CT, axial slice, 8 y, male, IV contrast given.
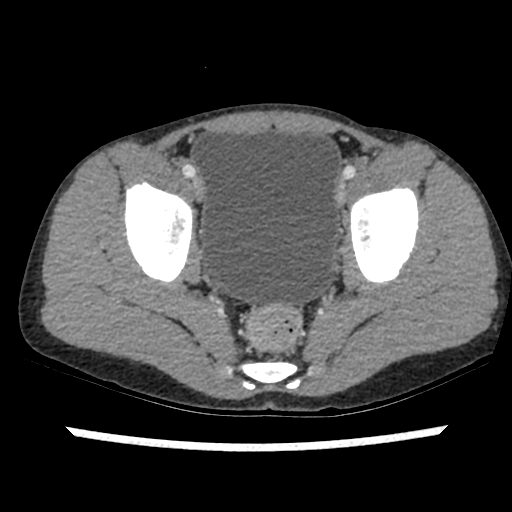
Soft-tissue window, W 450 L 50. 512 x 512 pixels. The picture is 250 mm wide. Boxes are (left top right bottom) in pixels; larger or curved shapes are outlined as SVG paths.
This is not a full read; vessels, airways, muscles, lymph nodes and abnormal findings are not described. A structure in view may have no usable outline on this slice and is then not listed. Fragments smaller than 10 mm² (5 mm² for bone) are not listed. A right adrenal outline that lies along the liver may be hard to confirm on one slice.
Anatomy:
| Structure | Location |
|---|---|
| Urinary bladder | outline M202 132L232 135L309 132L328 136L339 147L341 165L334 185L337 231L333 276L324 291L302 306L282 302L252 306L222 293L205 273L201 257V228L206 187L190 155L194 140Z |
| Rectum | outline M276 304L294 308L300 313L302 328L299 339L294 348L285 352H270L256 349L252 346L247 334L246 317L256 308Z |
| Bones | outline M144 182L176 195L191 210L192 227L186 261L180 272L168 282L144 272L130 249L125 233L126 191Z; outline M268 362H285L294 365L296 367V370L278 381L263 382L246 374L242 368V366L245 364Z; (245 384 253 387); (286 379 299 388); outline M394 188H408L415 196L418 227L414 245L393 279L373 282L365 277L356 261L351 239V209L364 196Z |
| Skin surface | outline M269 102L325 108L367 125L412 134L442 150L468 173L483 194L510 246V300L495 342L487 354L437 381L384 401L347 409L288 412L226 411L181 405L97 379L37 352L24 337L20 326V288L40 222L69 172L91 152L122 136L217 108Z |